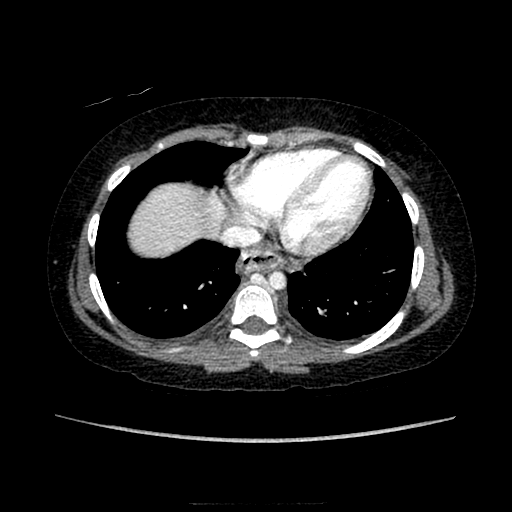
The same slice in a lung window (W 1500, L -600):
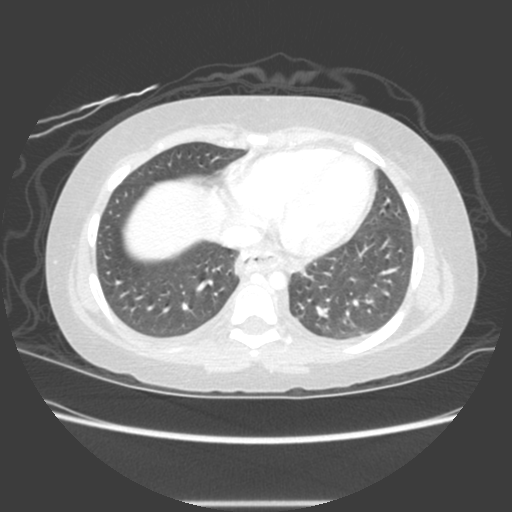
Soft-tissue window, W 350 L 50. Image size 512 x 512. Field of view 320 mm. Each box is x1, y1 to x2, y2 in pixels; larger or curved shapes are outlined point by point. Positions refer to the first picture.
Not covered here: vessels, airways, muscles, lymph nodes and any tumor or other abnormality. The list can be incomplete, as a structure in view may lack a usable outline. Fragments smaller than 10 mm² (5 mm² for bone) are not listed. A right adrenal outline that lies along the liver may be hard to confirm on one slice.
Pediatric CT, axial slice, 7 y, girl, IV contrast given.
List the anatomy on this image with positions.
[{"structure": "spinal canal", "location": ["x1=242 y1=318 x2=266 y2=334"]},
{"structure": "right lung", "location": ["outline [194, 141, 241, 148, 246, 152, 212, 179, 185, 178, 162, 181, 152, 186, 127, 220, 125, 244, 128, 251, 141, 260, 162, 260, 201, 240, 216, 242, 238, 252, 234, 272, 239, 282, 217, 314, 199, 327, 183, 335, 152, 337, 127, 326, 106, 301, 96, 271, 98, 226, 111, 193, 133, 170, 172, 146]"]},
{"structure": "left lung", "location": ["outline [378, 168, 397, 190, 411, 224, 413, 257, 405, 297, 396, 312, 374, 331, 346, 339, 316, 335, 290, 312, 289, 278, 295, 272, 304, 273, 310, 262, 353, 235, 372, 205, 376, 191, 374, 172] with a hole [318, 307, 326, 309, 324, 316, 317, 312]"]},
{"structure": "heart", "location": ["outline [310, 144, 334, 146, 359, 156, 371, 172, 373, 189, 364, 217, 348, 238, 323, 253, 303, 256, 281, 249, 246, 219, 230, 197, 226, 176, 230, 167, 244, 156]"]},
{"structure": "esophagus", "location": ["x1=240 y1=251 x2=278 y2=271"]},
{"structure": "liver", "location": ["outline [168, 182, 185, 182, 211, 194, 222, 222, 210, 233, 173, 253, 154, 258, 139, 257, 130, 249, 128, 225, 144, 197]"]},
{"structure": "bones", "location": ["x1=88 y1=214 x2=98 y2=244", "outline [91, 275, 94, 275, 97, 279, 109, 313, 109, 317, 104, 313, 93, 296, 89, 283]", "outline [124, 166, 129, 167, 128, 172, 114, 187, 109, 189, 109, 179, 116, 171]", "outline [235, 329, 238, 329, 247, 335, 261, 335, 265, 334, 269, 330, 274, 330, 277, 332, 278, 337, 272, 341, 263, 343, 257, 347, 252, 348, 245, 343, 230, 336, 231, 331]", "x1=232 y1=286 x2=275 y2=323", "x1=248 y1=135 x2=267 y2=143", "outline [399, 313, 402, 315, 399, 325, 384, 340, 360, 352, 349, 353, 346, 351, 349, 348, 362, 343, 376, 333]", "outline [356, 143, 362, 144, 372, 150, 380, 157, 384, 164, 380, 165, 357, 151, 354, 147]", "outline [404, 194, 407, 194, 415, 202, 417, 206, 418, 217, 416, 222, 412, 220, 408, 212, 403, 198]", "x1=412 y1=247 x2=424 y2=287"]},
{"structure": "skin surface", "location": ["outline [216, 96, 298, 96, 360, 106, 402, 124, 434, 152, 451, 177, 463, 204, 476, 264, 471, 311, 461, 332, 445, 352, 423, 367, 344, 387, 242, 392, 188, 391, 151, 385, 100, 367, 74, 348, 54, 313, 46, 270, 52, 219, 70, 176, 105, 134, 132, 116, 173, 102]"]}]